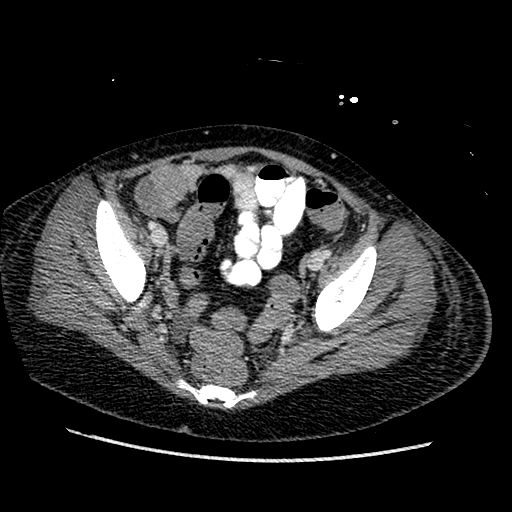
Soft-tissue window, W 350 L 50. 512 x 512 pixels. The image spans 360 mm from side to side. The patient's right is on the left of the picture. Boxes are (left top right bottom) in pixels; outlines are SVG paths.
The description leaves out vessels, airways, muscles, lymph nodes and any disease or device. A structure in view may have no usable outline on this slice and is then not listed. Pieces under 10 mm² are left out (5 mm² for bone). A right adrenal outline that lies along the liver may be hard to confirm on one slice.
Axial CT, girl aged 12, with intravenous and oral contrast.
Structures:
Large intestine: outline M190 161L207 162L214 166L228 181L230 188L229 199L214 220L211 242L204 257L197 263H189L178 257L176 225L146 215L133 197L136 184L146 173L171 163Z; outline M180 265H184L191 268H198L202 270L205 274V279L189 290L182 289L178 281V268Z; outline M195 292H207L210 293L213 297L207 309L200 316L196 318H188L185 317L183 314V307L189 296Z; outline M226 305L241 311L245 319V328L242 331L228 326L214 327L211 325L210 322L213 313L218 308Z; outline M282 275L291 276L299 283L301 288L300 295L279 329L274 330L272 335L265 341L253 343L247 337L248 327L263 309L271 281Z; outline M314 187L330 190L340 196L343 200L346 212V221L339 230L328 231L320 228L312 223L307 217L304 202L305 195L309 189Z
Rectum: outline M196 325L213 331L231 330L240 336L243 341L241 359L248 370L244 382L235 386H219L198 381L193 377L192 360L195 352L189 342V333Z
Small intestine: outline M256 163H277L292 174L301 176L305 182L303 208L294 230L282 238L279 263L261 272L258 286L241 289L225 283L218 267L223 257L235 259L232 239L238 230L230 180L220 169L227 164Z
Bones: outline M102 201L110 205L125 238L138 253L145 268L144 285L133 301H128L116 289L100 257L96 239V216L98 206Z; outline M181 380L197 391L203 386L211 385L226 388L233 392L236 397L251 392L255 393L252 397H244L240 399L230 407H226L224 405L225 402L217 397L207 398V403L204 404L200 402L188 389L179 386Z; outline M371 246L375 250L376 259L372 277L362 300L339 325L330 330H322L315 319V306L318 296L366 248Z
Skin surface: outline M221 124H250L287 130L337 150L367 171L446 240L473 268L489 302L491 336L485 357L476 371L435 401L377 427L335 439L277 445H216L190 437L149 431L106 417L40 385L20 354L1 294V217L5 210L29 192L114 148L169 132Z